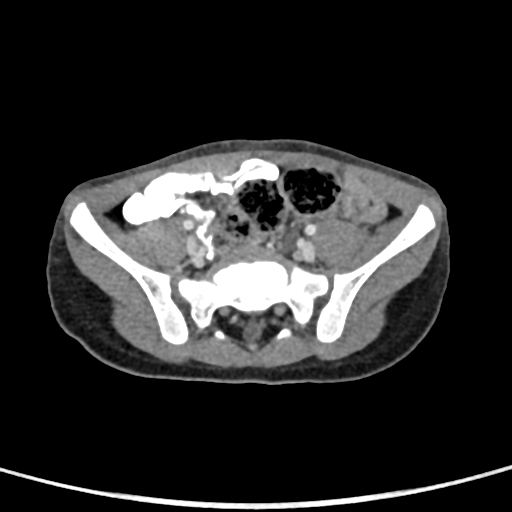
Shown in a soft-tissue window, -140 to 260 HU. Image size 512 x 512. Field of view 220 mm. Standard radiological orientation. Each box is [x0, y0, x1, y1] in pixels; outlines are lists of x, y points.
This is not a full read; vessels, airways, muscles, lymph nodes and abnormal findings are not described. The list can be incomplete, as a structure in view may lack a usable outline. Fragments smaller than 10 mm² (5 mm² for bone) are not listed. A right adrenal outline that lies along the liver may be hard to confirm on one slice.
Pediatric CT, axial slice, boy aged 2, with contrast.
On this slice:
Large intestine: [123, 192, 158, 224]; outline 299,165 326,167 343,178 355,180 385,203 387,214 378,223 364,226 334,213 305,217 289,211 284,229 271,236 232,235 223,219 223,203 245,182 253,179 273,181 289,168
Small intestine: outline 247,158 261,158 273,163 279,170 278,175 274,179 249,178 230,195 224,192 214,195 205,191 186,195 190,200 197,199 204,208 216,210 216,216 209,226 214,258 207,261 204,257 208,250 195,233 194,218 188,213 180,213 177,209 170,216 162,217 158,208 144,195 144,188 152,180 169,171 189,173 210,170 232,174
Skeleton: outline 82,202 101,230 119,249 140,265 169,276 170,298 181,313 187,328 187,338 184,342 175,344 163,337 152,305 138,281 126,269 89,243 71,224 72,212; outline 255,261 272,261 281,265 286,271 288,283 295,267 326,278 327,290 313,298 307,321 300,323 292,308 280,301 265,309 249,311 232,305 219,306 213,310 209,323 200,327 192,317 191,303 180,293 179,282 183,279 212,282 218,271 231,264; outline 420,205 429,209 433,216 434,226 417,241 381,263 368,276 351,302 339,336 330,342 321,341 317,336 318,319 330,300 334,276 352,272 379,254 408,224
Outer skin contour: outline 274,138 316,142 395,168 428,184 441,199 449,229 447,284 433,325 407,356 378,373 343,382 264,384 158,379 126,373 103,363 62,328 50,304 46,264 56,217 72,190 93,178 200,144 229,139